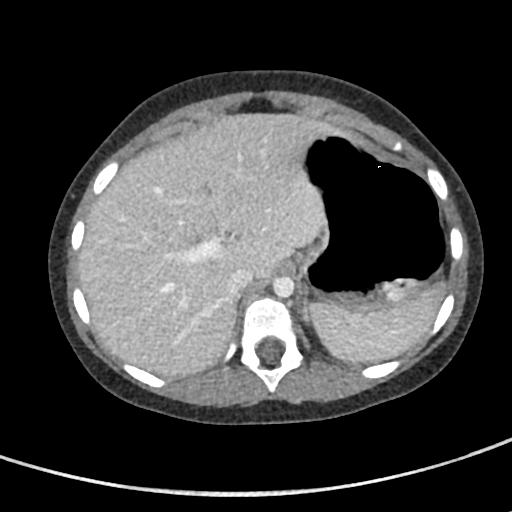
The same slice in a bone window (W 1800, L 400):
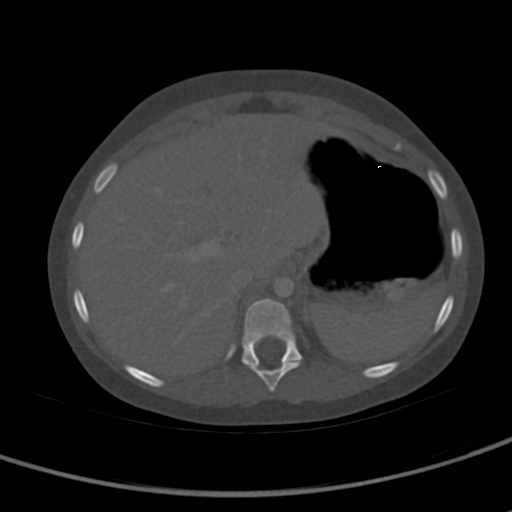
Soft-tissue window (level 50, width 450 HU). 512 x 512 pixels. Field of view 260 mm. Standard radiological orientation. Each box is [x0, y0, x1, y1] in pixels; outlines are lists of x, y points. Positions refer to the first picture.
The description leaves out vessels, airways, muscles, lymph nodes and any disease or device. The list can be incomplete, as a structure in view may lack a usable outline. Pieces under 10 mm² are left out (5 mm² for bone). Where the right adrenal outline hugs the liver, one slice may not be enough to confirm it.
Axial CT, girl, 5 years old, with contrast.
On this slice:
Liver at outline 264,113 295,115 331,126 326,132 309,139 300,155 301,172 321,204 323,222 319,233 310,243 288,253 271,277 255,280 244,288 227,346 219,360 210,367 191,375 169,377 122,361 96,331 82,284 83,238 94,202 120,168 146,148 212,120; about 114.1 cm² on this slice. Spinal canal at [254, 338, 284, 365]. The stomach is at outline 332,131 358,134 407,160 424,174 441,203 448,240 448,254 441,270 422,292 386,310 364,312 322,301 312,294 303,272 305,259 325,226 322,198 303,170 303,153 311,140; about 51.6 cm² on this slice. The left adrenal gland is at [303, 290, 309, 324]. The spleen is at outline 442,278 447,284 445,294 427,331 407,351 387,359 369,363 338,359 324,346 310,318 310,302 362,314 393,310 423,295; about 15.6 cm² on this slice. Skeleton at [72, 224, 83, 247]; [74, 291, 89, 320]; [94, 164, 116, 191]; [126, 366, 161, 386]; outline 262,299 274,300 285,307 289,315 295,344 301,357 298,365 286,372 272,389 254,370 245,364 242,358 242,338 246,312 254,302 with a hole 266,335 280,338 286,347 280,365 273,370 262,370 258,366 258,359 254,351 255,344; [364, 362, 395, 377]; [428, 171, 446, 196]; [434, 298, 453, 329]; [450, 231, 461, 256]. Outer skin contour at outline 237,70 308,71 365,88 402,112 446,158 463,182 477,216 483,246 479,300 456,353 434,377 413,391 362,411 321,421 252,425 199,423 150,411 117,397 93,378 72,349 56,315 48,275 50,236 70,184 104,139 148,97 189,78.